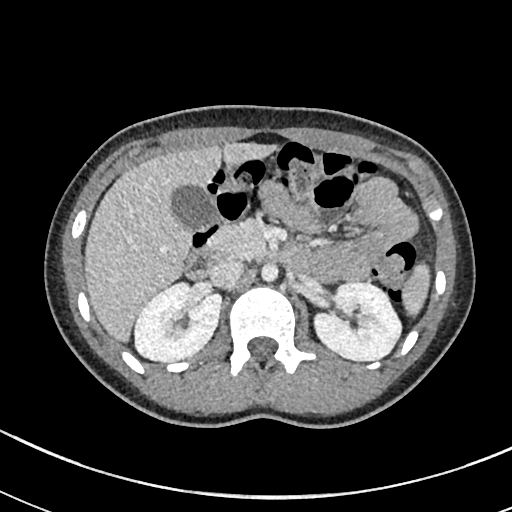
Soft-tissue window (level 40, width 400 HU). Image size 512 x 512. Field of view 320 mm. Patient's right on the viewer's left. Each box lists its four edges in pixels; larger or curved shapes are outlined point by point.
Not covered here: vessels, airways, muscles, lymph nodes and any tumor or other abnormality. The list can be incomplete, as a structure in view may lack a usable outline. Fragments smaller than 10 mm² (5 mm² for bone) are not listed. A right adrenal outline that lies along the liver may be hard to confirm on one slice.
Axial CT, 12-year-old girl, contrast given.
Outlined structures:
- Spinal canal: left=248, top=336, right=277, bottom=359
- Liver: outline (228, 143) (277, 146) (259, 157) (233, 162) (222, 157) (205, 183) (181, 181) (168, 189) (166, 206) (171, 217) (190, 232) (190, 244) (181, 272) (144, 302) (133, 320) (128, 341) (114, 339) (96, 315) (84, 270) (88, 229) (100, 202) (119, 176) (141, 162) (163, 154)
- Gallbladder: left=169, top=183, right=217, bottom=230
- Spleen: left=403, top=262, right=430, bottom=317
- Pancreas: left=219, top=219, right=269, bottom=260
- Duodenum: outline (217, 233) (219, 234) (217, 245) (225, 257) (220, 259) (210, 267) (209, 272) (205, 278) (199, 280) (193, 280) (188, 278) (185, 272) (190, 252) (193, 249) (201, 248) (204, 246)
- Small intestine: outline (354, 174) (369, 179) (386, 177) (393, 180) (399, 187) (399, 197) (419, 216) (417, 235) (396, 240) (382, 251) (375, 264) (375, 281) (352, 279) (322, 283) (301, 271) (282, 266) (280, 252) (290, 241) (322, 247) (343, 239) (362, 237) (367, 228) (352, 210) (348, 210) (321, 233) (298, 232) (263, 210) (256, 192) (259, 185) (272, 178) (289, 194) (298, 196) (306, 193) (317, 181)
- Large intestine: outline (252, 159) (261, 159) (265, 164) (266, 171) (263, 178) (253, 189) (253, 198) (247, 213) (238, 220) (221, 226) (201, 246) (192, 247) (193, 232) (206, 228) (219, 217) (216, 204) (207, 188) (218, 168); outline (289, 140) (298, 141) (319, 150) (369, 160) (377, 166) (377, 172) (371, 176) (354, 172) (319, 179) (314, 181) (305, 192) (293, 194) (281, 183) (281, 171) (276, 165) (276, 157) (280, 147); left=377, top=240, right=417, bottom=302
- Right kidney: outline (179, 282) (189, 285) (187, 302) (192, 306) (210, 293) (221, 296) (215, 331) (206, 344) (189, 357) (173, 362) (148, 359) (134, 345) (135, 322) (157, 293)
- Left kidney: outline (347, 282) (366, 282) (379, 288) (400, 321) (399, 338) (391, 350) (379, 359) (348, 359) (328, 347) (316, 333) (314, 316) (319, 312) (337, 316) (353, 328) (358, 326) (356, 320) (360, 310) (356, 309) (349, 315) (340, 309) (333, 299) (338, 288)
- Bones: left=72, top=211, right=85, bottom=237; left=78, top=293, right=89, bottom=320; left=122, top=352, right=143, bottom=373; left=167, top=362, right=188, bottom=372; outline (264, 287) (279, 292) (289, 302) (294, 315) (294, 347) (301, 352) (312, 353) (315, 357) (302, 359) (294, 371) (289, 373) (274, 356) (278, 343) (272, 337) (260, 335) (247, 342) (246, 347) (250, 356) (241, 369) (233, 375) (230, 359) (234, 351) (230, 326) (232, 307) (246, 292); left=368, top=362, right=379, bottom=368; left=401, top=331, right=417, bottom=354; left=430, top=208, right=441, bottom=219; left=435, top=271, right=445, bottom=293
- Skin surface: outline (221, 104) (323, 108) (387, 126) (429, 152) (448, 176) (461, 201) (475, 261) (475, 287) (467, 317) (455, 339) (428, 373) (397, 401) (366, 419) (325, 429) (272, 419) (252, 419) (219, 427) (169, 423) (130, 405) (100, 382) (70, 349) (54, 321) (44, 283) (46, 241) (54, 212) (78, 171) (109, 138) (134, 123) (179, 110)